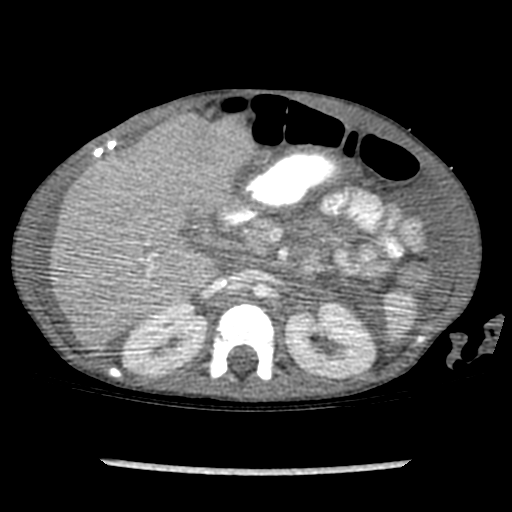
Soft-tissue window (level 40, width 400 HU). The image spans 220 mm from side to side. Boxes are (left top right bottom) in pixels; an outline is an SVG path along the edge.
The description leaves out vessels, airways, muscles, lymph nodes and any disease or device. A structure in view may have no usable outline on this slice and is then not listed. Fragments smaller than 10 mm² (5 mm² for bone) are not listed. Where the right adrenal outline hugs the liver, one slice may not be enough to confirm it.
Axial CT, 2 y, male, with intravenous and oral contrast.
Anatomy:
[{"structure": "liver", "location": ["outline M183 111H191L209 123L240 113L246 120L249 137L259 147L243 162L236 174L234 187L218 207L192 220L180 232L183 240L206 254L220 272L192 297L174 301L147 314L102 353H89L66 321L50 278L49 251L63 197L72 182L89 166L126 148L159 122Z"], "area": "55.0 cm²"},
{"structure": "right kidney", "location": ["outline M180 301L190 302L206 322L205 339L197 354L184 365L164 375H141L124 368L120 363V356L130 331L149 315Z"], "area": "8.5 cm²"},
{"structure": "gallbladder", "location": ["(187 216 217 235)"]},
{"structure": "duodenum", "location": ["outline M242 189L249 200L257 207L265 210V212L252 217L234 229L227 231L219 228L216 224L217 211L232 194Z"], "area": "2.2 cm²"},
{"structure": "large intestine", "location": ["outline M262 93L289 96L396 142L420 159L421 170L414 178L395 183L328 146L266 147L252 137L250 122L243 111L222 114L216 107L217 100L223 96Z", "(397 261 434 296)"], "area": "15.7 cm²"},
{"structure": "spinal canal", "location": ["(227 345 258 377)"]},
{"structure": "pancreas", "location": ["(242 215 277 245)"], "area": "1.5 cm²"},
{"structure": "stomach", "location": ["outline M308 148H320L337 155L349 168V176L337 185L318 191L301 203L283 210L266 209L248 197L245 185L258 170L287 152Z"], "area": "8.1 cm²"},
{"structure": "left kidney", "location": ["outline M328 300L337 301L352 310L364 323L374 341L376 361L361 374L341 379L314 375L298 366L288 352L284 335L286 320L292 314L303 311L311 313L314 319L310 336L315 348L326 355L339 351V346L325 337L318 325V309Z"], "area": "9.2 cm²"},
{"structure": "small intestine", "location": ["outline M349 185L368 188L385 203L393 200L406 218L421 216L428 251L405 255L393 272L381 279L332 274L308 279L297 273V263L309 244L358 245L363 241L366 235L362 230L341 218L324 215L318 207V199L323 193Z"], "area": "13.9 cm²"},
{"structure": "spleen", "location": ["(383 289 418 345)"], "area": "3.0 cm²"},
{"structure": "bones", "location": ["outline M242 304L249 307H258L270 321L273 334L271 340V372L268 379L258 375L259 359L257 352L251 345L246 343L234 345L229 350L225 358L226 370L222 374L217 377H213L211 374L210 365L213 360L215 339H222V335L217 328L220 325L221 317L231 308Z"]},
{"structure": "skin surface", "location": ["outline M217 90L305 92L359 104L408 132L442 160L463 185L475 210L481 234V265L477 283L464 311L400 377L352 395L287 400H219L125 389L87 375L65 361L24 308L14 285L10 254L20 215L40 183L81 146L135 114L183 96Z"]}]